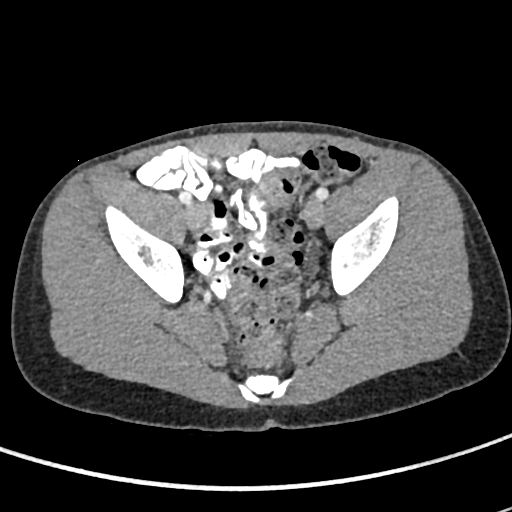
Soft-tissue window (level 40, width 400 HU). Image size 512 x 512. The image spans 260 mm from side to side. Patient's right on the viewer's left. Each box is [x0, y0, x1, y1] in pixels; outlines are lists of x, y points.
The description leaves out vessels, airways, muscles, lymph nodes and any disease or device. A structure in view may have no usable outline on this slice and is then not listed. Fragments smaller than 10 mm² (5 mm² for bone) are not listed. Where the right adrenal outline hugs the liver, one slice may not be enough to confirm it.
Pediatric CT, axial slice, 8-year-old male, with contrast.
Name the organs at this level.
Small intestine, large intestine and rectum.
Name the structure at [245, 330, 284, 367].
Rectum.
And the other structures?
- Small intestine: outline 177,144 186,145 208,157 234,156 257,147 274,157 292,156 298,160 295,166 271,168 258,178 257,195 265,205 262,243 265,251 259,258 259,265 247,257 240,257 230,266 230,290 224,300 212,292 192,263 196,248 193,237 210,222 207,204 182,187 169,191 150,189 142,185 136,176 139,166
- Large intestine: outline 313,142 358,154 362,158 361,171 353,179 338,185 319,183 307,173 303,177 292,208 293,218 303,229 306,242 301,265 304,280 301,305 294,318 280,319 273,327 263,329 241,345 236,340 227,312 233,288 230,269 243,259 260,268 262,257 268,252 264,247 268,210 258,193 260,179 276,169 297,168 300,157
- Bones: outline 109,206 119,210 140,228 176,250 183,271 182,293 177,301 170,302 163,298 120,255 108,228 105,213; outline 258,375 274,376 277,378 277,382 279,384 286,380 290,381 287,384 283,394 279,397 273,397 272,395 274,392 272,390 266,393 257,393 253,391 252,393 258,398 258,400 248,400 243,396 239,386 244,386 248,378 251,376 254,377; outline 391,197 397,200 398,215 389,249 356,287 346,294 339,294 334,288 331,276 331,256 334,244
- Skin surface: outline 273,120 329,124 400,141 429,154 456,177 473,200 510,285 510,349 496,367 473,385 391,415 326,428 278,429 252,434 133,425 70,409 35,390 23,376 14,356 11,304 16,269 28,226 53,186 72,169 92,158 155,136 207,124